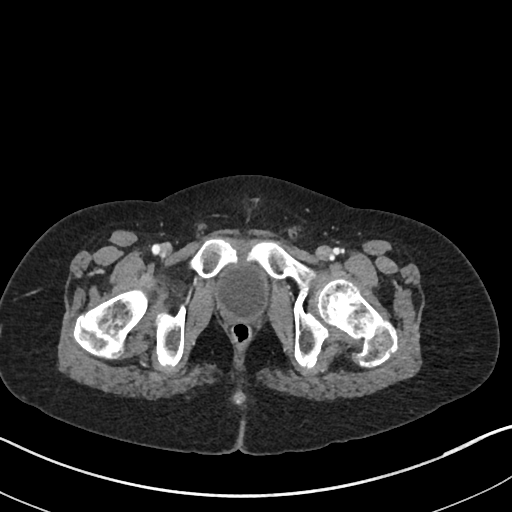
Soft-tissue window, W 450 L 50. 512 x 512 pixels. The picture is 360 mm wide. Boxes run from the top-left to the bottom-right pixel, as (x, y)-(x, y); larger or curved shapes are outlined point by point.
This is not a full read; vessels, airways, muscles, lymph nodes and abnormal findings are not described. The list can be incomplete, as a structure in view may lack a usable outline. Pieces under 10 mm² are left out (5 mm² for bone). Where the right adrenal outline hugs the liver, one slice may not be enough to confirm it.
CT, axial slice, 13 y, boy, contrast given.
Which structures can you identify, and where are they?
| Label | Position |
|---|---|
| Urinary bladder | outline (234, 264) (256, 265) (261, 269) (266, 279) (267, 293) (264, 309) (257, 317) (248, 321) (238, 322) (225, 319) (217, 304) (216, 289) (218, 279) (224, 269) |
| Rectum | (231, 323)-(251, 352) |
| Right proximal femur | outline (129, 291) (140, 292) (146, 298) (147, 306) (141, 317) (126, 333) (121, 354) (111, 359) (93, 354) (74, 337) (74, 326) (77, 318) |
| Left proximal femur | outline (340, 279) (347, 280) (354, 285) (361, 296) (395, 332) (397, 340) (395, 351) (377, 365) (365, 366) (355, 362) (351, 357) (352, 353) (363, 350) (365, 339) (352, 337) (336, 325) (325, 321) (320, 314) (318, 299) (321, 291) (327, 285) |
| Other bones | (156, 307)-(185, 365); (191, 240)-(236, 277); outline (262, 242) (276, 244) (312, 273) (301, 306) (306, 314) (310, 314) (327, 330) (327, 336) (321, 343) (315, 363) (311, 367) (301, 365) (294, 355) (296, 341) (294, 306) (303, 287) (290, 275) (281, 278) (273, 277) (256, 259) (248, 258) (253, 247) |
| Outer skin contour | outline (242, 174) (285, 180) (354, 208) (398, 214) (429, 226) (451, 241) (477, 273) (497, 319) (499, 347) (487, 378) (468, 395) (394, 429) (315, 451) (269, 457) (237, 451) (213, 456) (184, 455) (114, 441) (49, 417) (20, 400) (1, 383) (1, 291) (28, 250) (51, 226) (78, 210) (97, 204) (120, 200) (159, 200) (202, 182) |